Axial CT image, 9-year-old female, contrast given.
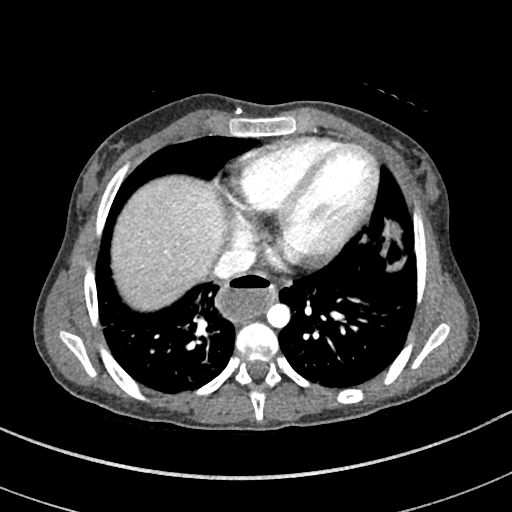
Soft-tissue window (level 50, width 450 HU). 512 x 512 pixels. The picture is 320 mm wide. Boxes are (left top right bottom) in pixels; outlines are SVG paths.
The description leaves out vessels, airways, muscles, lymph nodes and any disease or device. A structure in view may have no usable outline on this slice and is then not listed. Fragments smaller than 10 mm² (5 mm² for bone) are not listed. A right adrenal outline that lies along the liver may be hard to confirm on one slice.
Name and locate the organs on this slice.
Spinal canal: outline M257 360L264 362L267 368L266 373L261 378H253L248 370L249 362Z
Right lung: outline M207 136L241 138L251 140L253 144L227 159L211 178L172 171L144 181L123 202L115 216L109 240V277L119 302L130 312L145 316L172 309L193 288L200 287L189 307L195 306L197 310L191 318L194 324L191 338L183 348L191 352L205 343V357L199 364L207 365L209 372L216 370L208 360L210 338L220 331L208 328L213 324L203 312L213 310L219 318L233 325V348L225 366H219L220 371L214 377L194 387H189L194 381L187 373L184 387L169 393L139 381L114 356L104 334L107 326L100 320L96 263L110 209L126 179L159 150Z with a hole M187 321L190 322L189 332L175 329L177 324Z with a hole M170 341L172 350L166 354L160 348Z; about 48.8 cm² on this slice
Left lung: outline M382 169L397 185L409 215L413 233L411 250L415 257V306L401 348L380 371L360 383L339 385L333 380L330 385H325L319 379L312 381L301 375L280 347L278 336L296 313L280 299V291L290 288L295 280L327 266L351 242H356L359 249L376 247L377 254L385 262L383 271L386 274L402 271L408 258L402 223L391 215H384L379 234L375 238L370 235Z with a hole M314 287L318 291L310 297L312 314L307 316L303 312L304 290L310 293Z with a hole M342 295H357L373 303L378 313L387 315L383 318L371 316L369 324H362L355 319L359 314L355 304L347 301L337 304L334 301Z with a hole M331 309L353 317V322L360 326L358 332L355 334L348 329L343 336L337 329L338 323L327 315Z with a hole M314 323L320 330V337L303 340L301 335L305 331L311 332Z with a hole M324 334L334 343L343 364L335 357L323 338Z; about 55.4 cm² on this slice
Heart: outline M294 138H327L356 144L373 158L378 177L373 205L358 231L322 266L286 273L252 251L233 246L229 175L243 155L274 142Z; about 62.2 cm² on this slice
Esophagus: outline M252 272L263 274L273 282L275 298L272 305L264 312L250 319L241 321L228 319L216 306L214 301L216 295L232 278L240 274Z; about 8.9 cm² on this slice
Right breast: outline M98 153L101 155L102 160L99 168L96 196L90 212L85 217L81 218L78 215L77 211V197L82 191L86 171L90 163Z; (110 140 123 151); about 3.9 cm² on this slice
Left breast: outline M397 143L420 151L430 161L435 172L438 185V198L434 205L429 204L425 198L424 174L421 173L416 177L415 175V171L420 164L421 158L413 153L400 149L397 146Z; about 3.2 cm² on this slice
Liver: outline M170 175L201 180L218 192L227 212V233L212 267L200 281L167 305L139 310L125 301L116 284L111 260L112 237L131 196L144 185Z; about 46.7 cm² on this slice
Skeleton: outline M61 332L72 334L77 336L81 340L89 362L95 371L94 376H91L86 371L78 357L62 339L60 335Z; outline M88 268L93 274L96 290L97 319L95 325L92 323L90 319L84 293V279Z; outline M126 165L127 169L109 206L101 231L98 233L96 231V222L98 217V209L104 192L116 173Z; outline M102 349L105 350L134 381L139 393L144 399H139L128 394L115 382L105 366L102 358Z; outline M233 358L239 359L237 366L216 389L207 394L197 393V391L200 388L217 377L226 368L230 360Z; outline M280 117H291L295 121L296 128L290 133L258 136L235 135L230 130V123L232 120H254Z; outline M254 323L263 324L268 327L273 332L276 338L277 350L274 353L271 352L269 347H267L261 352L265 357L268 358L267 360H251L249 359V355L252 349L246 346L245 351L242 352L238 349L236 345L237 336L240 331L246 326Z; (236 363 251 383); outline M253 392H257L264 395L261 419L256 418L251 397V394Z; (266 363 280 385); outline M278 358H284L290 367L303 378L308 383V385H300L290 377L279 366L277 360Z; outline M348 389L359 390L362 394V398L356 402L351 403H343L339 401V394L344 390Z; outline M410 344L411 350L409 357L402 370L392 382L388 384L385 383V379L391 365L400 353Z; outline M441 324H445L449 327L447 335L440 344L434 347L422 359L417 367L413 368L412 365L414 361L424 348L431 335Z; outline M414 214L417 215L421 220L426 252L425 283L421 299L419 301L418 266L415 249Z
Outer skin contour: outline M195 94H218L262 104L317 100L348 106L395 127L428 154L445 186L451 248L473 298L479 322L475 347L451 380L417 399L358 419L265 433L213 432L131 419L83 401L58 383L38 352L33 325L40 292L62 242L76 181L93 153L115 131L152 110Z